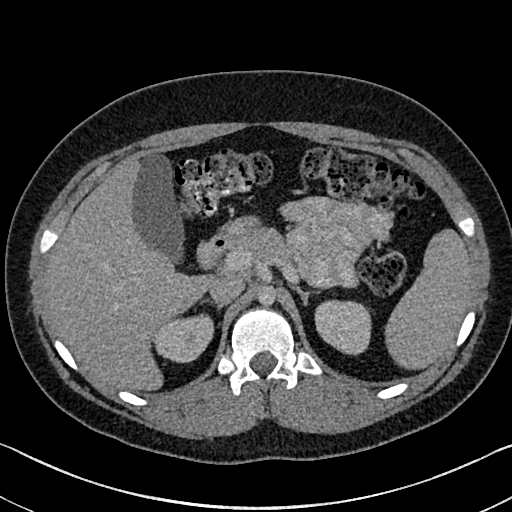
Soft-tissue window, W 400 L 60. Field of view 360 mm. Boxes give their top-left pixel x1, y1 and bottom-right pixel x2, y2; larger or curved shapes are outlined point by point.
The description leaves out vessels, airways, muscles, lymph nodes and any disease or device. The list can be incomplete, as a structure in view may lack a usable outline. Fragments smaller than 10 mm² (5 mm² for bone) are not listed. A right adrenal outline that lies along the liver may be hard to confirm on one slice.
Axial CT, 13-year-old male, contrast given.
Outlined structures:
[{"structure": "vertebral canal", "location": ["x1=250 y1=352 x2=277 y2=375"]},
{"structure": "liver", "location": ["outline [134, 160, 139, 161, 139, 167, 131, 192, 130, 214, 138, 236, 164, 256, 180, 274, 215, 275, 209, 287, 188, 309, 156, 328, 149, 349, 160, 370, 163, 385, 155, 392, 123, 389, 91, 374, 57, 334, 45, 295, 48, 262, 74, 212, 107, 176]"]},
{"structure": "gallbladder", "location": ["outline [150, 154, 162, 154, 171, 163, 173, 188, 183, 224, 184, 261, 180, 265, 174, 264, 146, 242, 134, 224, 132, 216, 134, 189, 140, 165]"]},
{"structure": "spleen", "location": ["outline [448, 228, 461, 237, 468, 256, 469, 289, 463, 316, 453, 340, 431, 365, 420, 370, 404, 369, 392, 360, 386, 350, 386, 325, 397, 303, 419, 276, 428, 244, 439, 230]"]},
{"structure": "stomach", "location": ["outline [250, 214, 258, 215, 263, 223, 257, 229, 241, 237, 233, 239, 226, 233, 219, 232, 216, 230, 218, 227, 238, 216]"]},
{"structure": "pancreas", "location": ["x1=216 y1=268 x2=236 y2=279", "x1=234 y1=228 x2=289 y2=260"]},
{"structure": "duodenum", "location": ["x1=196 y1=234 x2=233 y2=272"]},
{"structure": "small bowel", "location": ["outline [315, 196, 342, 203, 366, 204, 394, 215, 393, 239, 386, 242, 373, 240, 355, 259, 353, 269, 359, 281, 357, 287, 336, 285, 319, 289, 306, 282, 297, 270, 285, 238, 296, 224, 284, 219, 278, 208, 284, 202]"]},
{"structure": "large bowel", "location": ["outline [223, 148, 238, 152, 258, 150, 266, 153, 273, 162, 271, 180, 265, 185, 225, 197, 220, 202, 218, 212, 213, 216, 196, 220, 186, 219, 176, 191, 176, 161, 186, 157, 205, 156]", "outline [321, 145, 374, 155, 403, 168, 426, 186, 425, 197, 410, 202, 411, 215, 404, 221, 391, 210, 361, 200, 337, 199, 328, 192, 323, 181, 307, 178, 301, 169, 305, 152, 313, 146]", "x1=355 y1=251 x2=407 y2=297"]},
{"structure": "right adrenal", "location": ["x1=200 y1=298 x2=215 y2=306"]},
{"structure": "left adrenal", "location": ["outline [288, 285, 298, 286, 302, 291, 321, 292, 310, 293, 308, 296, 307, 305, 304, 306, 302, 303, 301, 296, 296, 291, 289, 288]"]},
{"structure": "right kidney", "location": ["x1=154 y1=312 x2=214 y2=363"]},
{"structure": "left kidney", "location": ["outline [328, 299, 354, 300, 369, 311, 372, 322, 371, 338, 367, 349, 363, 353, 358, 355, 341, 353, 328, 345, 318, 335, 314, 322, 314, 312, 319, 304]"]},
{"structure": "bone", "location": ["outline [46, 230, 55, 234, 57, 237, 47, 249, 42, 251, 42, 238]", "outline [57, 341, 60, 342, 69, 352, 76, 366, 74, 368, 68, 364, 60, 355, 55, 345]", "outline [120, 392, 128, 392, 133, 394, 144, 400, 145, 403, 141, 405, 136, 405, 125, 401, 120, 397]", "x1=218 y1=358 x2=233 y2=373", "outline [257, 310, 273, 312, 289, 326, 293, 340, 292, 352, 295, 355, 293, 365, 296, 365, 298, 355, 302, 352, 313, 359, 320, 373, 313, 374, 298, 369, 296, 383, 289, 388, 285, 378, 268, 377, 277, 365, 278, 359, 269, 349, 261, 349, 248, 362, 258, 378, 244, 381, 239, 387, 239, 393, 235, 394, 230, 382, 230, 377, 238, 368, 232, 359, 234, 327, 245, 314]", "outline [398, 384, 405, 384, 406, 387, 402, 392, 397, 395, 388, 398, 382, 398, 378, 395, 382, 390]", "outline [470, 313, 473, 313, 473, 323, 464, 340, 458, 344, 457, 341, 460, 329, 466, 316]", "x1=459 y1=218 x2=473 y2=235"]},
{"structure": "body surface (skin)", "location": ["outline [236, 70, 301, 70, 337, 74, 400, 92, 428, 108, 448, 125, 490, 177, 511, 223, 510, 335, 479, 386, 439, 421, 393, 441, 347, 455, 309, 461, 264, 459, 214, 465, 146, 451, 90, 429, 52, 402, 28, 371, 10, 327, 2, 284, 2, 262, 14, 212, 39, 166, 73, 128, 121, 96, 166, 80]"]}]